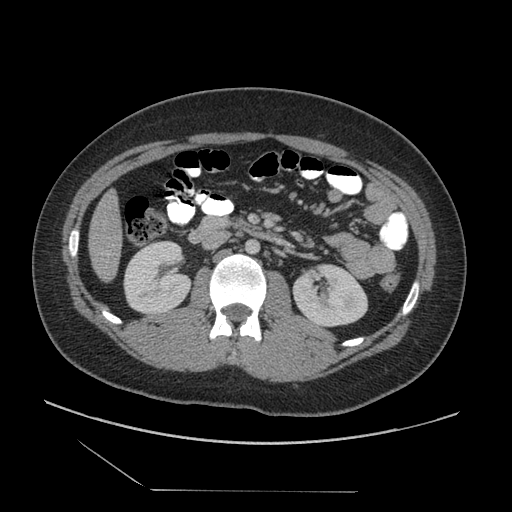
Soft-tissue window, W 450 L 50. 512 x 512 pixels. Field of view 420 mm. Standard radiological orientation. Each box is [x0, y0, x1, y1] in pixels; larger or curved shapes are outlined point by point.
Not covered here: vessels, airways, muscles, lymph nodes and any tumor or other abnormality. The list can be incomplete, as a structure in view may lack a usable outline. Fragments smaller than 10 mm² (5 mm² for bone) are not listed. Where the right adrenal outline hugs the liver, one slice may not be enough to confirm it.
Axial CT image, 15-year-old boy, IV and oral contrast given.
On this slice:
[{"structure": "spinal canal", "location": ["[225, 302, 248, 320]"]},
{"structure": "liver", "location": ["[88, 187, 122, 283]"]},
{"structure": "duodenum", "location": ["outline 208,214 230,218 239,221 256,230 279,234 295,246 295,248 286,247 273,241 257,237 235,227 217,229 209,233 204,239 199,242 191,241 188,237 190,232 200,223 202,218"]},
{"structure": "small intestine", "location": ["outline 198,146 220,147 230,153 232,164 226,172 208,173 202,170 200,176 194,178 192,183 197,190 207,187 227,196 233,202 234,210 223,215 203,212 197,207 185,225 177,225 172,223 166,214 166,201 160,196 160,190 163,182 171,175 174,153", "outline 285,147 326,161 342,162 366,182 380,185 399,203 407,216 410,234 406,244 394,253 396,266 393,270 360,279 345,265 340,251 320,239 324,234 347,231 362,241 377,244 380,228 364,216 368,202 363,196 344,196 331,201 327,196 330,186 323,177 308,181 300,188 294,181 298,173 292,170 284,170 261,182 248,178 247,166 257,156 269,150 281,151"]},
{"structure": "large intestine", "location": ["[123, 193, 169, 246]", "[378, 271, 401, 292]"]},
{"structure": "right kidney", "location": ["outline 159,241 172,242 181,248 181,258 173,263 163,264 158,270 159,273 162,276 184,274 189,277 190,286 185,296 171,309 160,313 142,313 130,307 126,301 124,275 128,263 141,249"]},
{"structure": "left kidney", "location": ["outline 319,264 330,264 340,268 350,274 359,284 368,302 367,310 360,318 342,326 322,326 308,319 297,308 293,294 294,283 303,272"]},
{"structure": "bones", "location": ["[70, 231, 77, 255]", "[103, 311, 120, 323]", "outline 236,254 254,260 260,267 265,281 265,296 257,313 259,340 240,334 240,327 253,312 249,306 241,302 230,303 219,310 226,317 231,333 217,335 214,338 210,337 210,332 216,321 216,310 210,297 210,281 218,264 224,258", "[343, 338, 362, 345]", "outline 414,284 417,284 418,288 417,297 409,311 403,313 404,304"]},
{"structure": "skin surface", "location": ["outline 247,86 324,96 382,120 406,137 428,160 445,186 461,225 465,244 465,286 455,324 445,345 428,368 408,385 350,413 331,417 275,417 250,409 165,403 117,389 90,377 70,363 53,344 38,311 32,281 36,226 48,194 74,157 105,130 147,106 192,92"]}]